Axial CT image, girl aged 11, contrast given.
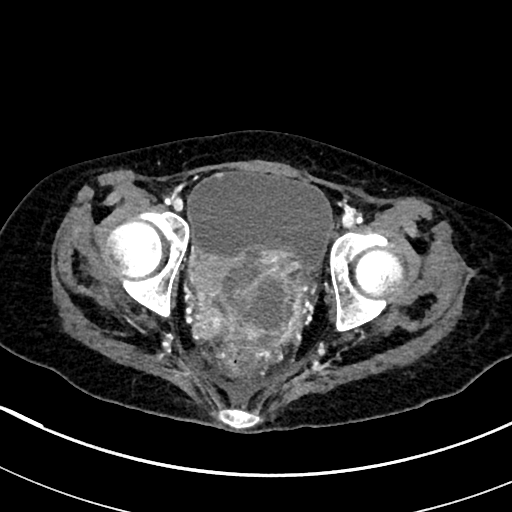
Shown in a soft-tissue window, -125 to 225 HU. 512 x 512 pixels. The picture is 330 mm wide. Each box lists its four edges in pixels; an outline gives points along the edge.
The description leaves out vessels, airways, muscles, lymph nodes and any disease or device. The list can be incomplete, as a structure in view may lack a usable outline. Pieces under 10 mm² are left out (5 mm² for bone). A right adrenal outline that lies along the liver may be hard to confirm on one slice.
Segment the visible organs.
[{"structure": "right femoral head", "location": ["left=106, top=222, right=161, bottom=277"]},
{"structure": "uterus and cervix", "location": ["outline (257, 251) (288, 255) (304, 272) (313, 272) (303, 318) (294, 336) (283, 346) (267, 352) (196, 337) (193, 333) (193, 300) (186, 276) (190, 258) (237, 259)"]},
{"structure": "urinary bladder", "location": ["outline (229, 171) (297, 180) (317, 187) (324, 194) (331, 212) (331, 226) (321, 258) (314, 267) (304, 269) (289, 253) (263, 249) (253, 249) (234, 257) (204, 257) (193, 252) (188, 198) (204, 179)"]},
{"structure": "rectum", "location": ["left=217, top=345, right=256, bottom=379"]},
{"structure": "left femoral head", "location": ["left=355, top=250, right=403, bottom=297"]},
{"structure": "other bones", "location": ["outline (148, 212) (158, 214) (169, 212) (179, 217) (188, 228) (187, 244) (171, 282) (169, 313) (167, 315) (161, 315) (142, 304) (132, 297) (124, 287) (124, 282) (127, 280) (141, 281) (156, 276) (166, 266) (170, 257) (172, 242) (153, 222) (141, 217)", "left=218, top=410, right=257, bottom=427", "outline (348, 233) (378, 234) (386, 240) (386, 243) (382, 246) (373, 246) (361, 250) (347, 264) (347, 278) (353, 289) (361, 296) (370, 300) (381, 300) (385, 305) (376, 316) (368, 321) (340, 330) (336, 325) (338, 310) (330, 256) (335, 242)"]},
{"structure": "outer skin contour", "location": ["outline (240, 130) (285, 132) (347, 150) (483, 208) (510, 223) (510, 359) (496, 364) (459, 393) (411, 411) (344, 425) (240, 436) (96, 399) (55, 373) (1, 348) (0, 228) (32, 188) (49, 174) (71, 164) (155, 144)"]}]